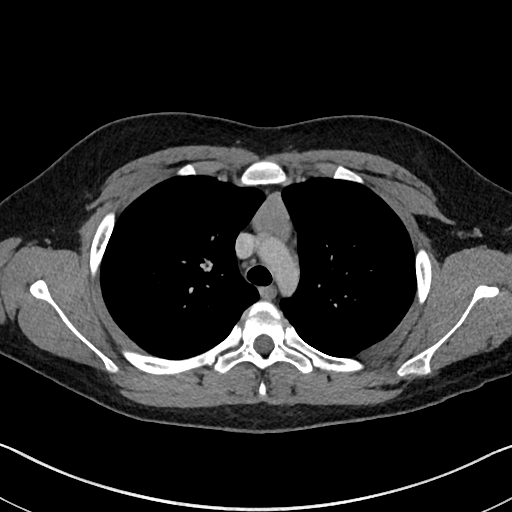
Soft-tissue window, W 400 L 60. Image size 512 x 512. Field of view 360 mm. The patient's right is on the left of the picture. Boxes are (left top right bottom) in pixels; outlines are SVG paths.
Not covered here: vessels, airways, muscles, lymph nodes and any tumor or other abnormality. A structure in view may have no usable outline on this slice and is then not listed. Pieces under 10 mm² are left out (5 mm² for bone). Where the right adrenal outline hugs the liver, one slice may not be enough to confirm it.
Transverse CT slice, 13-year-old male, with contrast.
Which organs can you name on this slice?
Vertebral canal, right lung, left lung, thymus and esophagus.
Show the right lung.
Outline M177 176H208L238 188H254L263 194L264 199L239 231L233 245L238 275L255 289L257 300L241 312L231 330L218 343L196 355L170 359L139 345L115 321L102 294L100 272L106 247L121 214L151 188Z with a hole M204 257L214 264L209 272L199 267Z.
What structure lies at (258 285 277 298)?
Esophagus.
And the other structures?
- Vertebral canal: (254 335 273 353)
- Left lung: outline M313 178L354 182L370 190L399 219L413 251L415 291L407 310L384 337L346 357L330 355L307 343L281 307L283 300L292 298L298 291L302 278L298 230L282 192L293 184Z
- Thymus: (252 191 291 242)
- Bone: outline M38 280H42L45 283L50 297L75 329L114 364L117 368L114 371L108 369L104 361L69 328L57 310L48 301L41 298H37L31 293L30 287Z; outline M108 215L113 216V226L100 260L95 270L92 272L90 266V251L92 242L98 227L104 218Z; outline M260 302H267L274 307L279 314L277 322L284 333L286 328H293L312 348L331 357L351 359L361 367L338 371L314 365L308 355L290 345L285 338L282 343L286 347L308 359L310 371L305 373L283 360L264 367L243 360L224 372L217 370L215 365L218 359L239 349L244 343L242 337L235 344L220 350L211 363H202L176 373H150L135 366L125 356L129 352L169 361H183L201 356L224 341L235 326L243 331L250 310Z with a hole M261 333L269 335L274 342V349L266 360L253 348L254 338Z; (180 165 194 173); (242 162 285 183); (259 384 265 394); outline M339 167L351 172L359 177L361 180L358 181L355 179L335 177L334 176Z; outline M480 285L496 287L498 289V292L494 296L481 297L474 302L463 321L432 353L429 359V371L424 373L412 372L405 375H400L398 371L406 362L437 343L456 325L468 308L476 288Z; (416 251 431 301)
- Body surface (skin): outline M156 112L202 114L255 126H282L350 114L390 118L431 134L489 180L510 190L511 374L434 405L399 415L281 433H240L135 419L108 409L1 355L0 201L97 128L121 118Z